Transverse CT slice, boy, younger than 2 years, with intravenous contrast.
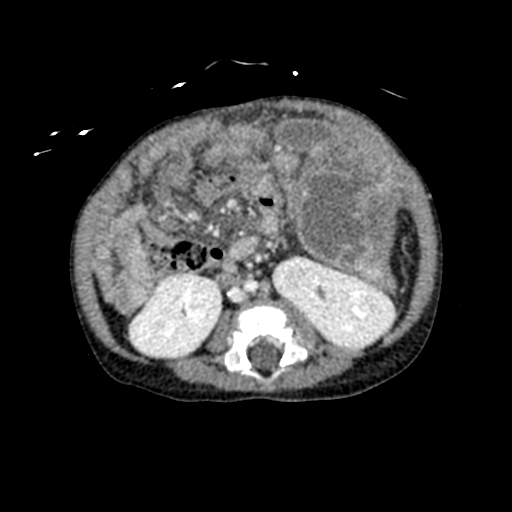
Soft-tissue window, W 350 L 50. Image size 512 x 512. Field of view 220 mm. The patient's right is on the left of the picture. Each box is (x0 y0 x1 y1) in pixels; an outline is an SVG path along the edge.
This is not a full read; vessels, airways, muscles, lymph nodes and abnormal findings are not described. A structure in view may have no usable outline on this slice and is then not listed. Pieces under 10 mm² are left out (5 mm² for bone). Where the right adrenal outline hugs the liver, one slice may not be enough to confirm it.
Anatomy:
Liver: (127 238 151 305)
Spleen: outline M287 118L313 119L346 126L369 137L387 158L398 184L394 240L389 252L397 283L396 294L390 295L365 279L314 259L300 243L296 230L301 205L298 182L309 151L305 148L290 150L276 140L274 129Z
Small intestine: outline M214 118L225 125L244 121L267 132L275 153L284 149L301 154L295 175L278 174L274 178L284 198L285 229L275 238L266 234L244 260L223 261L216 267L197 273H170L161 278L153 289L144 246L138 237H132L125 248V290L129 301L138 308L125 316L114 307L116 274L110 234L112 220L125 205L144 202L152 210L156 197L151 182L158 174L157 168L163 157L197 146L208 132L209 120Z with a hole M171 188L187 191L206 209L217 198L235 190L259 210L262 215L260 226L255 233L233 243L227 252L214 238L204 244L190 237L178 220L170 217L159 222L156 219L157 208Z
Large intestine: outline M130 166H133L134 172L131 188L125 201L111 218L108 227L115 290L114 301L108 303L102 297L98 280L92 269V246L104 201L112 186Z; outline M199 121H205L207 123V129L203 137L196 144L184 149L165 153L159 160L152 175L148 179H142L138 175L137 162L145 151L172 132Z; (277 176 299 220)
Right kidney: outline M184 273L204 276L216 284L221 298L217 322L190 354L169 359L149 357L130 342L129 326L164 279Z
Left kidney: outline M292 256L307 258L375 286L394 307L395 316L390 329L362 348L342 347L329 341L314 322L281 295L274 285L272 275L275 269Z
Bones: outline M261 306L279 309L285 315L283 326L290 328L292 331V342L306 351V356L303 359L298 358L288 364L287 371L282 372L275 378L272 375L280 366L286 344L284 341L281 342L278 338L269 334L257 335L245 348V354L250 364L249 370L258 377L242 373L241 370H230L225 363V356L233 346V333L241 331L239 327L240 314L246 310Z
Skin surface: outline M288 94L334 100L366 114L391 136L425 180L439 218L443 246L439 302L425 344L414 360L392 378L364 392L338 399L188 402L118 381L94 356L72 298L70 239L84 200L121 153L152 126L198 109Z